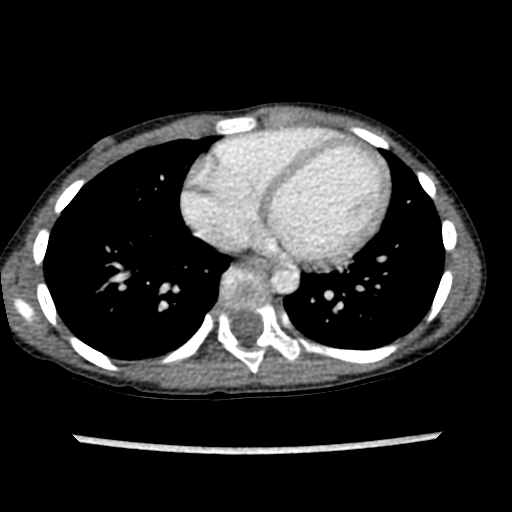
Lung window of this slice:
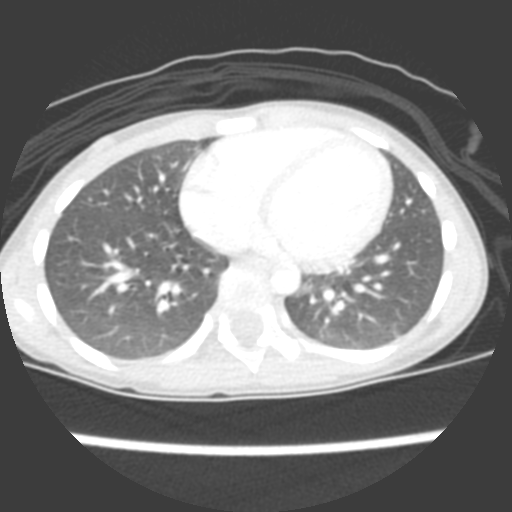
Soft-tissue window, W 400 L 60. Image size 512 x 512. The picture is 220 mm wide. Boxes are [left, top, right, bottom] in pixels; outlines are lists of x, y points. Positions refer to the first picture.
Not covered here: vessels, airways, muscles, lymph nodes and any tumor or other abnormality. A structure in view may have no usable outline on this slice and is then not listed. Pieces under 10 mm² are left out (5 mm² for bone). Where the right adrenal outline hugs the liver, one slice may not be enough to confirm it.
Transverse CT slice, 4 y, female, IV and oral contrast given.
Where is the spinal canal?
At [231, 310, 263, 343].
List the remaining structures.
- Right lung: outline 181,140 207,140 208,143 184,168 178,195 179,214 190,235 224,257 227,265 217,278 213,303 185,340 155,354 138,357 112,355 79,337 60,314 45,275 50,236 66,207 101,173 129,156 with a hole 112,256 138,271 128,281 129,286 124,292 120,293 113,285 106,284 115,272 106,265 with a hole 168,280 177,282 181,291 174,306 158,313 154,304 155,293 158,286
- Left lung: outline 389,156 398,159 411,171 433,205 443,247 439,281 425,313 405,333 373,347 333,345 302,331 292,321 285,299 317,289 333,313 344,308 344,301 330,282 335,276 350,271 360,252 382,227 393,193
- Heart: outline 286,127 315,127 348,134 367,144 385,161 389,188 379,222 371,235 344,259 302,263 251,250 231,250 199,236 184,219 181,209 184,185 194,166 212,147 239,134
- Esophagus: [248, 255, 269, 269]
- Bones: [15, 300, 32, 319]; [33, 230, 48, 263]; [37, 284, 55, 324]; [55, 180, 82, 212]; [71, 338, 115, 369]; outline 207,315 210,316 212,324 196,350 186,357 165,362 164,360 168,356 183,346 198,331; [218, 117, 253, 134]; outline 222,315 224,315 228,320 229,330 237,342 236,347 238,349 244,352 258,352 261,350 263,351 262,358 255,372 252,371 244,361 227,349 224,344 219,340 218,335 220,316; [225, 272, 242, 284]; outline 266,305 270,306 273,309 275,320 279,328 286,336 291,340 295,340 297,343 299,352 291,360 271,344 260,346 257,343 257,340 264,330 262,315 257,310; outline 300,340 303,340 311,346 318,346 323,349 329,348 339,350 368,351 391,346 395,348 393,351 381,359 373,362 358,363 340,359 325,353 308,350; [353, 128, 387, 147]; [418, 172, 435, 196]; [428, 272, 452, 319]; [442, 221, 456, 249]
- Skin surface: outline 272,102 323,103 365,114 385,124 414,146 451,186 475,227 486,267 481,301 454,337 428,356 396,371 323,391 281,396 154,395 81,377 33,356 19,344 1,305 4,301 0,282 1,245 64,168 100,140 148,120 178,113 229,110